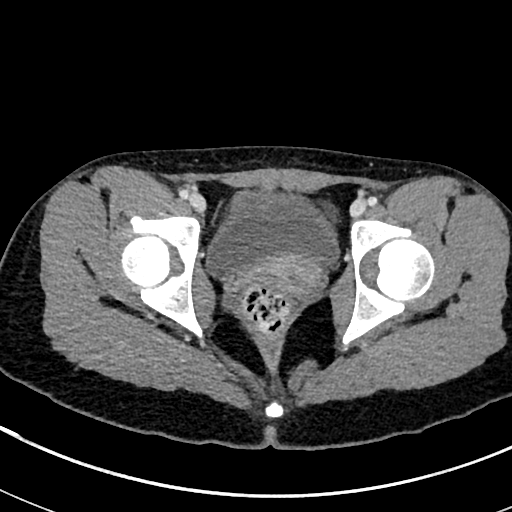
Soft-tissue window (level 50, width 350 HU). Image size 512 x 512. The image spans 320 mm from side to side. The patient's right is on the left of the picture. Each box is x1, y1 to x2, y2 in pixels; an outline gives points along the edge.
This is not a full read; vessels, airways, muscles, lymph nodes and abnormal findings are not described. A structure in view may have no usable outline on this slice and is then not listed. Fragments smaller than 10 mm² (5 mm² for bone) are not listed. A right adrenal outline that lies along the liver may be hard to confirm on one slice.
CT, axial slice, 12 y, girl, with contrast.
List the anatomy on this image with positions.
- Bladder: outline [245, 203, 310, 207, 332, 228, 337, 239, 338, 259, 326, 265, 296, 253, 277, 253, 227, 273, 211, 273, 205, 264, 208, 247, 232, 213]
- Rectum: x1=237 y1=285 x2=294 y2=349
- Uterus with cervix: outline [285, 254, 300, 256, 318, 264, 325, 270, 325, 280, 316, 293, 308, 297, 296, 297, 279, 287, 260, 281, 236, 283, 236, 276, 243, 268, 269, 257]
- Head of the right femur: x1=121 y1=236 x2=169 y2=286
- Head of the left femur: outline [396, 239, 409, 239, 421, 244, 428, 251, 433, 261, 434, 272, 429, 287, 423, 294, 413, 299, 392, 299, 380, 289, 376, 282, 378, 253, 384, 245]
- Remaining bones: outline [134, 216, 143, 220, 191, 217, 199, 224, 197, 252, 191, 274, 191, 297, 195, 318, 201, 329, 200, 336, 154, 309, 141, 298, 144, 287, 158, 287, 170, 278, 180, 276, 185, 270, 185, 264, 178, 248, 165, 238, 155, 233, 135, 232, 131, 223]; x1=266 y1=403 x2=282 y2=416; outline [363, 220, 376, 220, 410, 231, 407, 237, 392, 237, 371, 247, 359, 261, 361, 282, 380, 295, 392, 301, 401, 302, 404, 308, 399, 313, 344, 343, 343, 337, 350, 324, 356, 299, 351, 230, 355, 222]
- Body surface (skin): outline [225, 146, 302, 146, 433, 162, 469, 176, 509, 206, 510, 399, 414, 435, 394, 437, 364, 447, 299, 453, 271, 448, 185, 445, 161, 437, 128, 433, 67, 411, 2, 375, 0, 257, 29, 208, 65, 176, 96, 158, 139, 150]